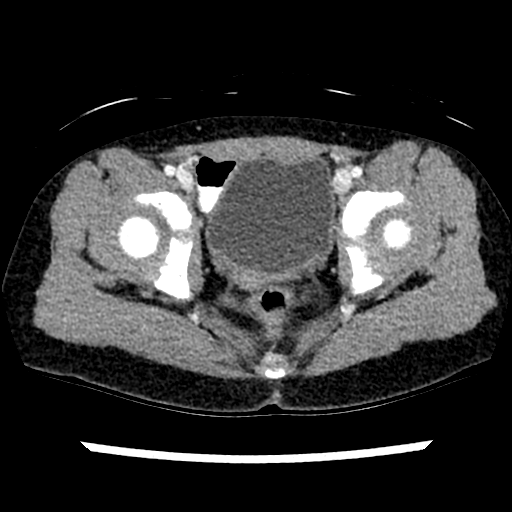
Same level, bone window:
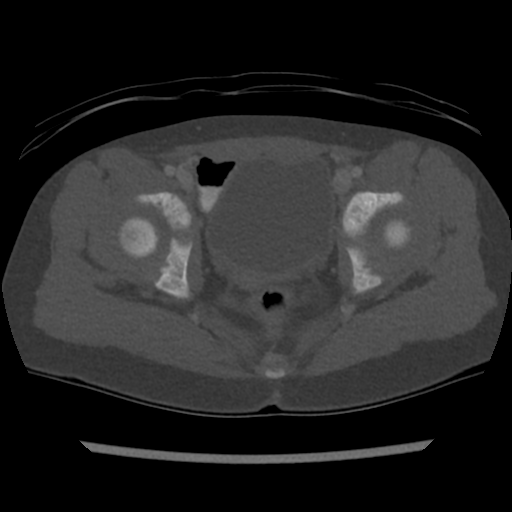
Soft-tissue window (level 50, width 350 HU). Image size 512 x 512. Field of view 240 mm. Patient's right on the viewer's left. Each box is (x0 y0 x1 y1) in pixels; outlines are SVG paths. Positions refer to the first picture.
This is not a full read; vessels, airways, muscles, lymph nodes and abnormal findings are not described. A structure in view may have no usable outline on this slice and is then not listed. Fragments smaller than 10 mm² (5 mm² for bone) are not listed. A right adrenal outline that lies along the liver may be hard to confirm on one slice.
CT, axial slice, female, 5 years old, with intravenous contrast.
Structures:
| Organ or tissue | Where |
|---|---|
| Right femoral head | outline M133 216L142 217L149 220L154 228L157 237V246L155 250L151 254L142 258H135L129 255L122 247L118 238L117 230L119 224L126 218Z; 3.0 cm² |
| Small intestine | outline M202 155L216 160H238L209 213L206 215L198 208L193 172L195 160Z; 3.5 cm² |
| Urinary bladder | outline M311 156L326 160L333 183L335 219L328 259L302 273L261 277L235 269L216 257L208 245L206 227L216 202L238 165L259 157L289 163Z; 28.5 cm² |
| Uterus and cervix | outline M217 263L248 276L269 280L271 282L246 291L239 289L214 270L212 266Z; 1.6 cm² |
| Rectum | outline M281 284H286L292 289L296 297V303L283 333L275 339H265L259 333L248 315L243 299L248 293L254 290Z; 4.7 cm² |
| Left femoral head | outline M390 219L404 220L409 224L411 228V239L404 248L397 250H389L384 244L382 230L384 224Z; 1.7 cm² |
| Other bones | outline M157 192H169L174 194L185 204L191 216V221L185 229L173 228L163 213L157 207L152 204L142 203L137 198L141 194H152Z; outline M173 239L184 243H189L191 245L187 261V282L189 292L185 297H177L172 295L158 288L155 284L160 275V269L165 263L170 248V242Z; (267 370 282 377); outline M363 191L398 192L402 196V200L394 205L387 206L379 210L370 219L363 233L356 237H351L344 231L342 217L350 199L356 193Z; outline M354 246L364 252L366 265L373 273L378 275L381 279L379 284L362 292H356L352 285L353 271L348 254V248Z |
| Skin surface | outline M232 115L297 116L388 128L440 142L465 156L482 174L510 215V301L488 355L478 364L450 378L384 401L326 411L263 409L233 414L204 413L151 403L75 379L46 375L32 368L18 348L1 301V273L26 215L45 183L75 158L119 138L189 120Z |